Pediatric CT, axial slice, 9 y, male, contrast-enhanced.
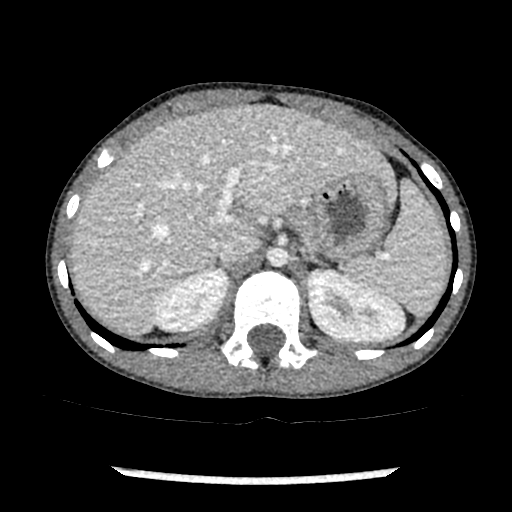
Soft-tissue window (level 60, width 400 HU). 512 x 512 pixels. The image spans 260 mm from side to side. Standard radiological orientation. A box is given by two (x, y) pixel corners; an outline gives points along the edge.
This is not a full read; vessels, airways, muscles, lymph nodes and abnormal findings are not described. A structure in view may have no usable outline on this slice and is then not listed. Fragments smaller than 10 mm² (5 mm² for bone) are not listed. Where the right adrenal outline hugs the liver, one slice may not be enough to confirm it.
On this slice:
[{"structure": "spinal canal", "location": ["(246, 324)-(286, 353)"]},
{"structure": "right lung", "location": ["outline (81, 309) (84, 310) (84, 312) (93, 321) (108, 332) (120, 338) (124, 338) (130, 342) (143, 345) (144, 347) (139, 349) (125, 349) (123, 347) (119, 347) (111, 343) (106, 338) (97, 333) (87, 323) (81, 312)"], "area": "about 1.4 cm² on this slice"},
{"structure": "left lung", "location": ["outline (448, 290) (448, 297) (432, 325) (418, 337) (412, 339) (411, 338) (436, 311) (443, 296)", "(435, 193)-(447, 214)"], "area": "about 1.0 cm² on this slice"},
{"structure": "liver", "location": ["outline (254, 104) (298, 110) (370, 144) (393, 171) (396, 185) (393, 208) (383, 183) (374, 174) (356, 171) (340, 175) (298, 197) (280, 213) (258, 215) (256, 221) (261, 231) (258, 235) (247, 234) (225, 242) (211, 266) (194, 271) (166, 288) (155, 300) (153, 324) (148, 331) (136, 334) (112, 327) (86, 303) (73, 271) (72, 234) (88, 191) (102, 174) (160, 126) (201, 112)"], "area": "about 95.9 cm² on this slice"},
{"structure": "spleen", "location": ["outline (404, 177) (417, 186) (431, 206) (446, 249) (447, 271) (443, 290) (433, 308) (424, 315) (412, 313) (398, 300) (352, 279) (345, 272) (350, 261) (381, 249) (400, 210) (400, 182)"], "area": "about 18.9 cm² on this slice"},
{"structure": "stomach", "location": ["outline (355, 173) (369, 174) (382, 186) (388, 201) (387, 223) (383, 235) (370, 249) (347, 259) (333, 260) (324, 254) (320, 244) (315, 221) (316, 197) (329, 183)"], "area": "about 13.3 cm² on this slice"},
{"structure": "pancreas", "location": ["outline (296, 208) (307, 210) (310, 213) (314, 222) (320, 247) (319, 249) (314, 248) (306, 242) (293, 220) (289, 217) (289, 213)"], "area": "about 1.8 cm² on this slice"},
{"structure": "right adrenal gland", "location": ["(217, 262)-(229, 268)"]},
{"structure": "left adrenal gland", "location": ["(301, 253)-(329, 265)"]},
{"structure": "right kidney", "location": ["outline (212, 268) (219, 268) (227, 274) (228, 285) (223, 302) (210, 321) (204, 326) (190, 331) (165, 332) (160, 330) (154, 322) (154, 311) (160, 296) (190, 275)"], "area": "about 8.8 cm² on this slice"},
{"structure": "left kidney", "location": ["outline (320, 268) (334, 270) (394, 300) (405, 316) (403, 331) (387, 341) (360, 342) (341, 341) (320, 329) (312, 319) (307, 297) (308, 276) (313, 270)"], "area": "about 13.5 cm² on this slice"},
{"structure": "skeleton", "location": ["(57, 261)-(67, 287)", "(66, 195)-(79, 217)", "(91, 333)-(114, 352)", "(97, 149)-(113, 167)", "(150, 348)-(177, 358)", "outline (267, 271) (276, 272) (290, 280) (298, 291) (299, 341) (307, 350) (316, 352) (298, 368) (291, 364) (286, 367) (280, 364) (278, 354) (285, 343) (286, 335) (279, 326) (269, 322) (254, 325) (246, 335) (246, 341) (252, 350) (249, 359) (257, 365) (255, 368) (243, 366) (240, 360) (235, 366) (231, 364) (222, 351) (234, 332) (238, 289) (254, 274)", "(355, 349)-(383, 359)", "(414, 329)-(433, 349)", "(421, 163)-(442, 188)", "(450, 211)-(460, 231)", "(453, 269)-(462, 293)"]},
{"structure": "outer skin contour", "location": ["outline (205, 82) (298, 86) (361, 100) (392, 117) (442, 163) (455, 182) (471, 221) (475, 269) (471, 292) (458, 322) (429, 359) (395, 379) (345, 395) (308, 399) (207, 398) (173, 393) (121, 375) (98, 362) (77, 343) (56, 310) (46, 275) (48, 231) (58, 199) (87, 153) (133, 111) (164, 92)"]}]